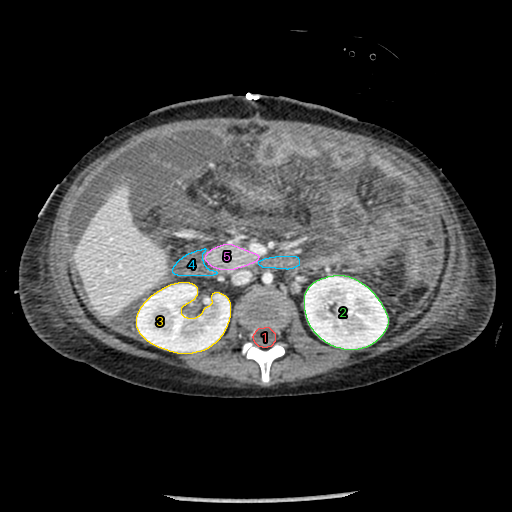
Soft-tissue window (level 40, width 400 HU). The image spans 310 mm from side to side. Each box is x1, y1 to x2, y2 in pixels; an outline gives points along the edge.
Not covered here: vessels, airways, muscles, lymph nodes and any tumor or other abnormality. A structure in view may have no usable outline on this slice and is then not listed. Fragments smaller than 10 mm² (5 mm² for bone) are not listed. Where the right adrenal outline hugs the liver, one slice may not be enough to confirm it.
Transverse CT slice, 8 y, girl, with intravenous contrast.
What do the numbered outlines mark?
1: spinal canal
2: left kidney
3: right kidney
4: duodenum
5: pancreas
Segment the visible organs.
| Organ or tissue | Where |
|---|---|
| Liver | outline [127, 183, 130, 184, 128, 205, 131, 219, 164, 252, 166, 272, 156, 284, 121, 311, 111, 317, 102, 317, 86, 293, 74, 249, 104, 202] |
| Right kidney | outline [178, 282, 189, 282, 197, 287, 195, 298, 181, 308, 185, 317, 198, 316, 212, 302, 211, 295, 214, 292, 225, 295, 230, 302, 230, 317, 223, 334, 204, 350, 192, 353, 169, 351, 147, 341, 136, 327, 136, 316, 143, 303, 157, 291] |
| Duodenum | outline [204, 248, 206, 249, 202, 254, 203, 262, 207, 268, 216, 271, 216, 274, 177, 275, 172, 272, 173, 266, 179, 259, 188, 253]; x1=258 y1=256 x2=299 y2=269 |
| Pancreas | x1=205 y1=244 x2=259 y2=269 |
| Spinal canal | x1=252 y1=327 x2=275 y2=347 |
| Left kidney | outline [333, 275, 344, 275, 358, 280, 375, 294, 385, 309, 388, 317, 387, 327, 372, 344, 358, 349, 335, 347, 321, 339, 310, 327, 304, 310, 304, 294, 316, 280] |
| Skeleton | outline [247, 343, 250, 343, 254, 347, 265, 352, 276, 345, 280, 345, 284, 349, 284, 353, 276, 357, 271, 362, 268, 374, 269, 379, 267, 381, 264, 381, 262, 379, 262, 371, 259, 364, 254, 359, 248, 358, 247, 353, 243, 351, 244, 346] |
| Outer skin contour | outline [239, 94, 281, 96, 310, 102, 381, 126, 410, 142, 439, 168, 471, 213, 493, 261, 493, 309, 487, 324, 473, 340, 455, 351, 362, 387, 280, 397, 206, 397, 159, 391, 112, 377, 62, 355, 35, 333, 20, 303, 18, 271, 32, 228, 56, 186, 99, 142, 154, 110, 187, 100] |